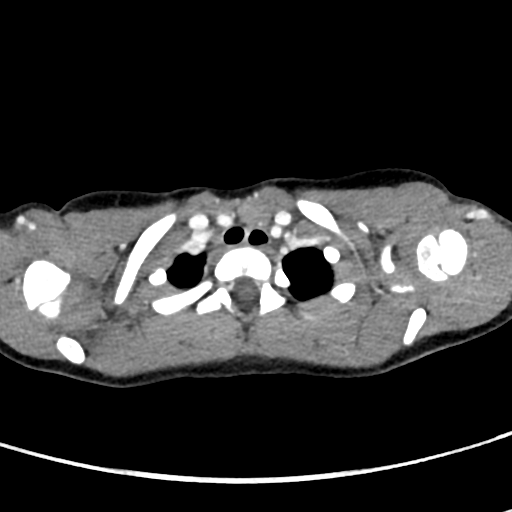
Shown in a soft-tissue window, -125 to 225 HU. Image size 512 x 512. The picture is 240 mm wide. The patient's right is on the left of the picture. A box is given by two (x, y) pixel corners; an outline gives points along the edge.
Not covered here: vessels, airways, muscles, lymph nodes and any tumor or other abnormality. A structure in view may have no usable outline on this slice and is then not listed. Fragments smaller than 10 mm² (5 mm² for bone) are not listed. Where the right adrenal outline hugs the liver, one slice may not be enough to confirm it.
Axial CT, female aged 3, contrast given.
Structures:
Right lung: outline (183, 254) (187, 254) (190, 256) (202, 255) (204, 257) (201, 275) (199, 279) (190, 286) (176, 285) (168, 278) (168, 271) (174, 264) (176, 259); 2.0 cm²
Thymus: outline (241, 203) (253, 203) (269, 207) (272, 213) (269, 224) (263, 225) (245, 223) (238, 217) (235, 209) (228, 213) (218, 213) (217, 211) (217, 207) (220, 204) (233, 204) (237, 206); 1.9 cm²
Esophagus: (247, 227)-(270, 247)
Left lung: outline (301, 247) (314, 247) (320, 250) (333, 272) (333, 283) (331, 287) (326, 292) (307, 300) (299, 300) (292, 295) (289, 290) (290, 281) (282, 267) (283, 258) (290, 252); 4.6 cm²
Bones: outline (41, 260) (53, 264) (69, 275) (69, 281) (57, 296) (59, 300) (58, 312) (52, 317) (42, 313) (38, 305) (33, 309) (30, 309) (27, 306) (23, 292) (23, 282) (26, 270) (35, 261); outline (61, 337) (69, 338) (75, 341) (80, 346) (84, 356) (82, 361) (72, 361) (59, 350) (57, 342); outline (171, 214) (175, 217) (172, 224) (148, 252) (140, 264) (126, 296) (120, 303) (117, 303) (115, 301) (117, 289) (129, 257) (140, 236) (150, 226); (149, 268)-(165, 285); outline (204, 282) (209, 282) (211, 284) (210, 287) (197, 299) (177, 311) (169, 314) (163, 314) (157, 311) (153, 306) (153, 303) (156, 300) (186, 292); outline (221, 287) (226, 290) (230, 298) (229, 308) (221, 302) (220, 306) (217, 309) (199, 313) (197, 311) (198, 304); outline (246, 247) (258, 250) (267, 258) (270, 264) (270, 273) (267, 279) (256, 279) (245, 273) (230, 280) (221, 281) (218, 279) (215, 274) (215, 269) (222, 257) (231, 250); outline (265, 282) (267, 282) (283, 298) (284, 301) (279, 307) (267, 311) (265, 313) (261, 313) (261, 288); (275, 268)-(289, 287); outline (300, 200) (317, 203) (324, 207) (335, 222) (339, 230) (339, 233) (320, 225) (307, 217) (298, 206) (298, 202); (324, 247)-(339, 263); (331, 283)-(354, 302); (381, 246)-(394, 272); (404, 308)-(426, 343); outline (449, 229) (457, 232) (465, 241) (467, 247) (465, 261) (457, 273) (447, 274) (447, 277) (443, 280) (433, 280) (419, 269) (417, 253) (418, 244) (428, 235) (433, 236) (438, 243) (439, 235) (443, 231)
Skin surface: outline (378, 168) (403, 168) (425, 173) (454, 192) (510, 217) (510, 323) (391, 371) (358, 378) (249, 375) (178, 379) (116, 388) (38, 371) (1, 357) (1, 210) (26, 203) (61, 204) (101, 190) (237, 187) (277, 177) (330, 177)